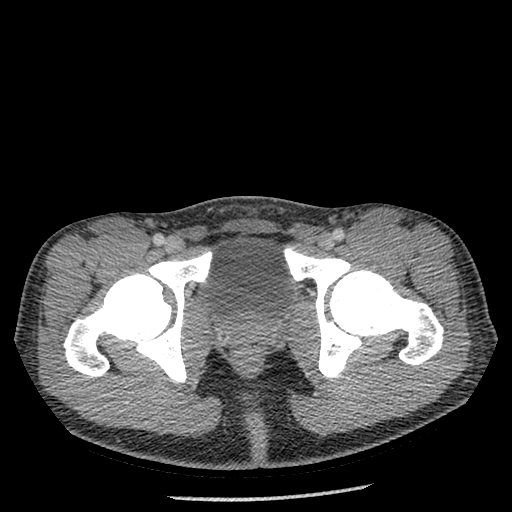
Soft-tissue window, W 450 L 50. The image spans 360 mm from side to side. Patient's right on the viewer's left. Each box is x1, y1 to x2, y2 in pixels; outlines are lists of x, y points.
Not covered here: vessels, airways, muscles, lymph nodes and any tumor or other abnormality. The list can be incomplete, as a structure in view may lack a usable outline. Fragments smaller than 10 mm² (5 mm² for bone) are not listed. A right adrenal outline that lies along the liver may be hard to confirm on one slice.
Axial CT, 15-year-old male.
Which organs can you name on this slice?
Urinary bladder, rectum, prostate, right femoral head and left femoral head.
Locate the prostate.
Outline [240, 322, 262, 322, 268, 326, 269, 331, 262, 338, 238, 339, 230, 334, 229, 327, 233, 323].
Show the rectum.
Outline [245, 342, 256, 343, 263, 347, 261, 358, 257, 365, 252, 369, 242, 368, 236, 362, 231, 352, 232, 348, 235, 345].
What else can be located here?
- Urinary bladder: outline [241, 237, 264, 238, 280, 249, 295, 289, 293, 302, 283, 311, 261, 318, 230, 319, 206, 310, 199, 302, 198, 291, 208, 278, 215, 246, 224, 240]
- Right femoral head: outline [137, 274, 147, 276, 161, 285, 161, 298, 171, 307, 166, 325, 156, 336, 146, 341, 134, 341, 108, 331, 101, 332, 95, 346, 108, 362, 106, 371, 95, 376, 78, 371, 68, 362, 64, 349, 71, 325, 101, 309, 108, 290, 116, 282]
- Left femoral head: outline [353, 271, 377, 274, 397, 295, 426, 304, 442, 328, 439, 348, 422, 362, 411, 364, 399, 357, 409, 343, 409, 332, 401, 327, 380, 335, 359, 335, 342, 329, 332, 315, 330, 296, 336, 284]
- Other bones: outline [206, 252, 209, 252, 211, 256, 205, 279, 203, 281, 188, 281, 183, 289, 184, 306, 180, 345, 185, 365, 185, 379, 178, 382, 174, 381, 153, 360, 141, 355, 136, 348, 139, 342, 151, 340, 162, 331, 170, 328, 174, 324, 178, 312, 173, 291, 159, 279, 153, 277, 148, 270, 160, 262, 188, 260]; outline [288, 248, 314, 258, 341, 259, 350, 266, 346, 274, 328, 286, 323, 300, 325, 318, 333, 321, 345, 332, 356, 335, 361, 341, 361, 345, 348, 356, 345, 367, 336, 377, 327, 377, 318, 367, 321, 338, 316, 311, 317, 284, 311, 277, 299, 280, 294, 278, 285, 255]
- Outer skin contour: outline [228, 196, 267, 196, 330, 208, 391, 204, 423, 212, 451, 228, 466, 246, 477, 268, 495, 330, 493, 349, 469, 396, 440, 419, 379, 447, 332, 461, 282, 469, 206, 471, 164, 465, 109, 451, 71, 432, 39, 391, 16, 344, 22, 291, 37, 252, 55, 232, 86, 218, 114, 212, 169, 212]